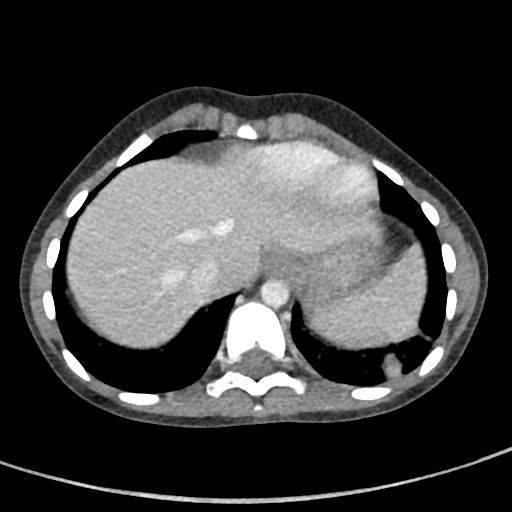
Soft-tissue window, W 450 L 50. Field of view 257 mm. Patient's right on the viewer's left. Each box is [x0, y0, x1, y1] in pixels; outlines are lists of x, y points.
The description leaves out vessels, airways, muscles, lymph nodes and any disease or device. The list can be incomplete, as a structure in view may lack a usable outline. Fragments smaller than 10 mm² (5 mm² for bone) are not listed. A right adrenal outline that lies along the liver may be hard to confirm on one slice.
CT, axial slice, 9 y, girl, contrast given.
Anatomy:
Spinal canal: outline 257,346 262,348 270,355 274,363 274,368 264,376 258,379 253,379 246,376 240,370 238,362 246,351
Right lung: outline 57,269 58,290 67,322 75,328 78,336 84,337 102,352 124,360 165,360 183,342 203,314 229,299 231,305 217,348 203,372 186,385 164,391 131,391 97,377 70,350 60,328 54,302 54,276; outline 177,132 201,132 209,133 210,136 204,139 189,139 168,155 162,155 160,157 151,157 149,159 144,159 141,161 133,161 133,159 141,152 143,152 163,136 175,134
Left lung: outline 294,325 296,326 297,335 309,345 307,351 316,351 312,358 312,360 315,362 322,362 325,360 327,361 333,356 343,360 349,360 352,358 362,358 364,360 367,358 377,358 378,363 375,369 362,367 359,370 359,374 361,376 370,376 375,381 373,383 349,383 347,381 337,381 335,379 331,379 321,373 308,360 308,358 296,344 292,333; outline 381,175 402,188 433,227 439,245 439,253 443,265 443,281 445,283 445,308 441,326 436,336 426,332 423,326 432,301 433,280 430,254 418,232 418,228 382,204 380,192
Heart: outline 294,140 315,143 342,157 366,164 376,184 372,210 292,197 230,169 216,158 217,153 236,144
Esophagus: outline 268,254 275,254 288,258 291,261 289,268 284,273 278,276 272,276 265,273 263,266 264,258
Liver: outline 175,157 218,164 259,186 297,200 369,212 381,223 382,242 347,241 299,258 267,252 262,259 262,271 255,279 198,306 166,340 155,344 136,344 111,338 86,320 70,289 68,256 76,225 89,205 117,175 141,164
Spleen: outline 416,241 423,252 427,283 423,306 410,331 389,341 349,347 331,341 310,325 311,312 368,288
Stomach: outline 355,241 369,242 385,250 387,263 380,276 355,293 308,311 294,280 295,265 303,258
Skeleton: [42, 291, 54, 319]; [46, 238, 59, 267]; [63, 350, 89, 380]; [66, 190, 87, 216]; outline 143,134 145,134 151,140 151,142 124,163 121,165 117,165 116,162 119,157; [119, 393, 158, 405]; outline 229,371 239,373 255,382 258,382 266,376 277,372 282,372 291,378 298,380 303,385 303,392 298,393 290,386 275,385 259,395 252,395 240,387 228,388 217,397 209,394 207,391 208,385 219,380; outline 247,303 262,304 275,314 281,326 285,342 281,358 276,358 271,352 261,348 256,341 251,348 242,352 238,359 232,362 228,361 230,358 226,339 230,318 237,308; [237, 125, 256, 139]; outline 372,387 388,388 389,391 385,395 372,400 358,399 352,395 352,392 355,389; [373, 160, 403, 184]; [419, 347, 443, 375]; [421, 202, 439, 225]; [442, 244, 456, 272]; [446, 290, 456, 319]
Outer skin contour: outline 193,86 242,94 298,92 339,102 383,133 458,200 483,245 487,288 481,314 467,346 451,371 437,385 402,407 355,420 179,427 136,421 110,413 76,394 58,377 30,331 20,298 20,268 30,233 61,183 120,120 156,96